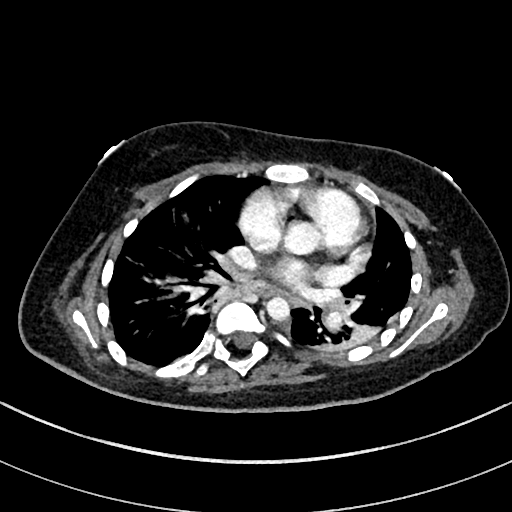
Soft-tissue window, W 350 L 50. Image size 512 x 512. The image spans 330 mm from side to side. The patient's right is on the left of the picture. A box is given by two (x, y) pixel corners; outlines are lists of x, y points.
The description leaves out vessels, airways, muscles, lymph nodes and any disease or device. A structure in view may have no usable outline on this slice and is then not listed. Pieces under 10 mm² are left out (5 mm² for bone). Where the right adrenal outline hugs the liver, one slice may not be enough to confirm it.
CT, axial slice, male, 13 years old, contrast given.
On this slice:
Right lung: outline (213, 176) (260, 180) (236, 209) (233, 224) (241, 238) (240, 243) (219, 251) (204, 245) (201, 240) (195, 241) (206, 257) (202, 261) (184, 245) (183, 251) (189, 259) (175, 255) (191, 269) (189, 273) (152, 269) (127, 255) (125, 257) (145, 270) (140, 279) (153, 291) (151, 295) (137, 299) (135, 304) (151, 300) (168, 302) (169, 310) (164, 318) (181, 317) (181, 329) (191, 318) (205, 320) (201, 340) (192, 350) (165, 363) (147, 363) (129, 354) (116, 337) (110, 307) (114, 266) (127, 239) (152, 211) (199, 180) with a hole (173, 207) (186, 209) (200, 230) (189, 236) (180, 226) (175, 228) (170, 217); area 51.9 cm². Vertebral canal at (233, 331)-(252, 349). The heart is at outline (300, 182) (324, 183) (349, 190) (363, 199) (373, 213) (375, 229) (369, 258) (364, 267) (344, 283) (315, 289) (282, 285) (259, 268) (242, 234) (239, 215) (250, 194) (264, 186); area 49.4 cm². Esophagus at (257, 286)-(277, 297). Left lung: (291, 308)-(324, 345); (332, 334)-(341, 342); outline (378, 209) (386, 212) (395, 221) (403, 235) (411, 260) (411, 277) (405, 304) (383, 325) (370, 325) (358, 323) (352, 318) (364, 297) (360, 294) (348, 296) (343, 288) (366, 269) (372, 255); area 22.8 cm². Bone at outline (76, 310) (80, 312) (83, 316) (89, 332) (96, 344) (95, 347) (92, 345) (84, 329) (74, 321) (73, 313); (97, 303)-(108, 326); (102, 260)-(113, 285); (108, 341)-(125, 364); (124, 220)-(137, 235); outline (206, 333) (209, 335) (211, 334) (214, 337) (214, 340) (211, 343) (211, 348) (207, 353) (199, 358) (193, 364) (193, 367) (188, 372) (178, 376) (165, 377) (157, 375) (156, 372) (159, 369) (175, 363) (193, 352) (201, 343); outline (193, 176) (195, 177) (193, 181) (184, 189) (175, 195) (170, 195) (177, 185); outline (217, 340) (221, 342) (221, 344) (229, 353) (227, 359) (231, 362) (238, 362) (250, 358) (252, 356) (252, 348) (254, 344) (258, 341) (266, 347) (267, 351) (242, 375) (223, 359) (217, 358) (214, 355); (216, 302)-(264, 333); (266, 165)-(307, 182); (277, 335)-(288, 345); (348, 346)-(371, 361); (356, 183)-(378, 203); (381, 329)-(395, 346); outline (440, 303) (444, 303) (447, 306) (446, 314) (442, 318) (436, 319) (429, 323) (399, 353) (391, 356) (390, 354) (393, 351) (400, 347) (428, 321) (432, 316) (434, 310); (400, 307)-(412, 327); (404, 232)-(415, 247); (411, 274)-(421, 292). The body surface (skin) is at outline (186, 121) (220, 122) (294, 136) (381, 146) (440, 169) (456, 183) (495, 239) (510, 272) (510, 309) (475, 349) (453, 365) (387, 397) (315, 411) (228, 414) (159, 407) (100, 391) (47, 365) (27, 349) (18, 327) (22, 294) (42, 250) (111, 148) (149, 128).